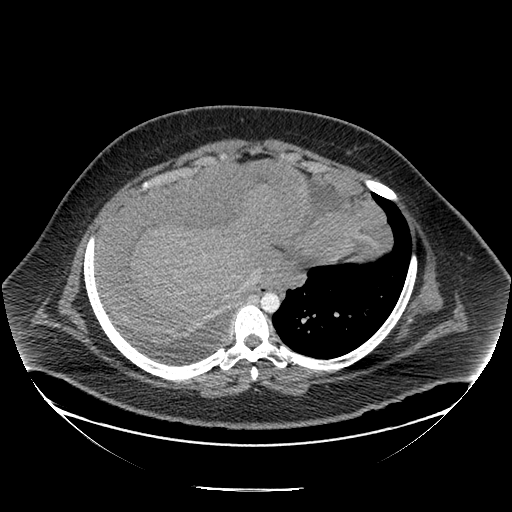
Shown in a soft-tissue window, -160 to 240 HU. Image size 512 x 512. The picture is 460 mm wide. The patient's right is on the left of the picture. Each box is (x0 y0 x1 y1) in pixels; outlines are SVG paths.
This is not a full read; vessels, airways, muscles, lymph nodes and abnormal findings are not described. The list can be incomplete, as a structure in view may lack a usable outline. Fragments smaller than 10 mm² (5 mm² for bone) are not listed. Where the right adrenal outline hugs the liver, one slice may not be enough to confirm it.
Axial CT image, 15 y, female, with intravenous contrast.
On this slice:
Liver at outline M257 182L276 191L288 219L282 240L252 289L189 321L170 319L149 307L134 290L129 276L134 248L141 235L160 224L199 229L225 226L238 216Z. Spinal canal at (245 334 260 347). Left lung at outline M376 195L395 204L408 226L412 243L406 275L396 302L381 325L365 341L341 355L313 357L295 351L281 339L273 323V315L287 296V291L301 288L315 268L341 264L366 266L392 254L395 246L393 229L387 213L375 200Z with a hole M335 311L340 314L337 318L332 315Z with a hole M305 315L311 318L301 324L300 318Z. Bones at outline M91 239L94 242L96 291L111 324L139 353L173 367L188 366L229 344H235L236 315L247 305L255 306L262 313L268 326V342L277 349L283 346L295 354L319 361L339 358L368 341L389 318L405 286L413 257L416 260V275L408 301L395 324L369 352L348 365L338 369H313L291 360L284 367H279L267 357H259L255 361L245 357L228 369L217 364L196 376L173 380L151 373L129 359L100 324L88 296L84 275V258Z with a hole M251 333L262 339V343L251 351L244 344V339Z; (251 367 258 379); outline M369 180L380 183L390 189L395 194V198H388L373 191L367 185V181Z. Skin surface at outline M214 105L304 110L360 126L401 153L475 228L507 270L511 287L492 354L471 384L441 385L377 411L335 423L292 429H210L130 413L58 379L31 371L24 364L9 323L2 284L35 243L64 195L93 159L126 131L169 112Z.